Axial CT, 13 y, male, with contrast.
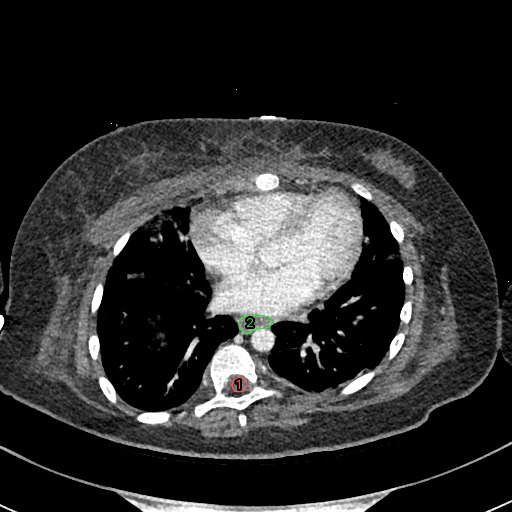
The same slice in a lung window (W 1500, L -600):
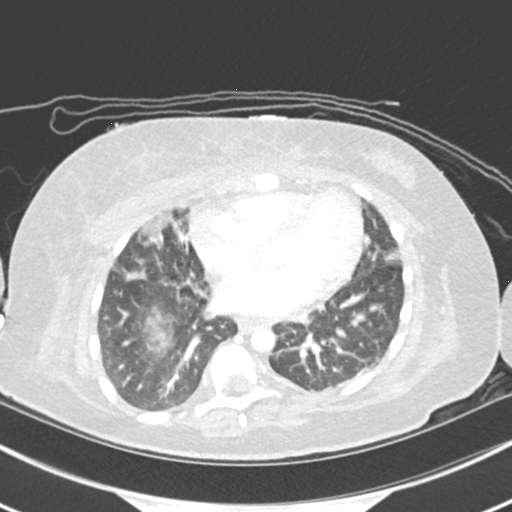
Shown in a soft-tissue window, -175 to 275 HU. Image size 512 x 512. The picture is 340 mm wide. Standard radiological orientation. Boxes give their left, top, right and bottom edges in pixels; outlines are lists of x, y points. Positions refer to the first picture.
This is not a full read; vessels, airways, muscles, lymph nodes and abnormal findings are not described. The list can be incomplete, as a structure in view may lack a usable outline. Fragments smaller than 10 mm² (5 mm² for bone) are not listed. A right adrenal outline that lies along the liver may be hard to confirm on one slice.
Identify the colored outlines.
1: vertebral canal
2: esophagus
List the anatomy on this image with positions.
Right lung at outline (174, 209) (186, 212) (187, 229) (184, 232) (178, 229) (177, 236) (182, 243) (187, 246) (190, 243) (193, 247) (209, 285) (208, 295) (198, 291) (207, 299) (204, 317) (227, 316) (237, 325) (237, 332) (215, 348) (197, 387) (183, 402) (149, 411) (124, 400) (108, 377) (102, 363) (98, 310) (108, 272) (131, 236) (141, 230) (149, 235) (152, 242) (160, 244) (162, 228) (169, 222) (176, 228) (178, 226) (172, 216) with a hole (157, 314) (161, 317) (158, 325) (169, 342) (159, 351) (156, 349) (158, 342) (151, 339) (151, 327) (147, 323) (149, 317) with a hole (195, 336) (200, 341) (188, 361) (179, 368) (177, 366) with a hole (177, 368) (179, 377) (167, 390) (165, 384). Heart: outline (271, 192) (335, 194) (352, 201) (361, 219) (362, 241) (357, 261) (347, 278) (326, 298) (316, 298) (290, 314) (218, 311) (214, 307) (214, 291) (208, 270) (190, 234) (191, 222) (204, 210) (226, 208) (243, 198). Vertebral canal at left=231, top=377, right=246, bottom=391. The esophagus is at outline (247, 314) (268, 316) (271, 318) (272, 322) (268, 327) (257, 328) (249, 333) (245, 333) (239, 327) (239, 320) (241, 317). Left lung at outline (362, 200) (373, 204) (380, 212) (398, 246) (404, 285) (399, 324) (376, 365) (334, 387) (307, 390) (271, 368) (268, 356) (276, 340) (272, 327) (278, 322) (306, 324) (309, 314) (321, 310) (350, 278) (368, 242) (363, 230) with a hole (309, 334) (319, 349) (315, 352) (308, 348) (302, 356) (300, 347). Bone at left=88, top=336, right=99, bottom=359; left=91, top=285, right=102, bottom=311; outline (101, 377) (105, 378) (113, 387) (115, 392) (115, 401) (111, 401) (105, 395) (100, 387) (99, 380); left=114, top=233, right=129, bottom=254; outline (146, 412) (164, 412) (168, 414) (168, 417) (166, 421) (161, 423) (146, 423) (140, 421) (138, 417); outline (231, 345) (239, 346) (247, 352) (253, 362) (254, 372) (257, 377) (254, 382) (251, 382) (241, 374) (230, 374) (224, 382) (220, 393) (226, 397) (238, 398) (248, 394) (255, 387) (274, 392) (254, 400) (242, 409) (225, 405) (216, 406) (198, 416) (195, 412) (196, 407) (208, 402) (217, 393) (210, 371) (212, 361) (220, 350); left=239, top=415, right=245, bottom=425; outline (262, 174) (271, 174) (276, 176) (277, 185) (267, 190) (260, 189) (256, 184) (256, 178); outline (371, 372) (373, 373) (373, 375) (365, 385) (351, 393) (343, 393) (343, 390) (350, 383) (360, 376); left=353, top=184, right=371, bottom=198; left=390, top=221, right=403, bottom=241; left=390, top=333, right=404, bottom=358; left=400, top=302, right=411, bottom=322; left=403, top=267, right=412, bottom=283. The body surface (skin) is at outline (256, 116) (320, 120) (376, 130) (401, 140) (428, 160) (473, 218) (489, 251) (498, 282) (503, 287) (510, 286) (510, 362) (497, 362) (471, 392) (439, 407) (421, 425) (405, 433) (338, 451) (263, 460) (183, 457) (121, 445) (57, 421) (1, 394) (0, 313) (5, 315) (1, 306) (1, 271) (8, 263) (28, 208) (53, 172) (84, 145) (120, 126) (166, 118).